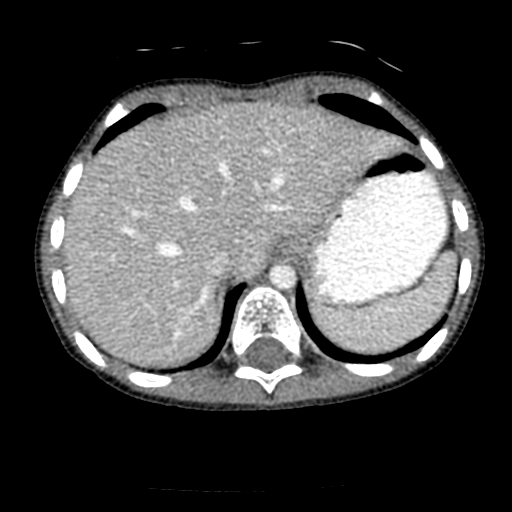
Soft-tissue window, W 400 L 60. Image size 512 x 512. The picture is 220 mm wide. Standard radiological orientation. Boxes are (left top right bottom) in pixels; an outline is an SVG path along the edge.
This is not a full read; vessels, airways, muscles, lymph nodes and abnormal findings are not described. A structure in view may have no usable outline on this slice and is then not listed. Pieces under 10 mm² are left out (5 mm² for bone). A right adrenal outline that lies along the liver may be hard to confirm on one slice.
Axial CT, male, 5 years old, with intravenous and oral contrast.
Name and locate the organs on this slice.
Liver at outline M229 102L312 105L396 136L408 145L384 150L365 162L347 180L313 227L278 237L267 249L264 268L231 283L224 292L219 323L212 339L192 359L163 367L134 363L103 346L80 320L72 304L66 273L65 235L76 189L96 157L130 132L158 120Z; about 96.9 cm² on this slice. Right lung at outline M147 105L156 106L157 109L108 139L106 138L108 131L114 125L135 110Z; outline M235 290H237L238 292L231 310L227 327L221 338V335L224 331L227 301L230 294Z; about 1.5 cm² on this slice. The spinal canal is at outline M267 339L274 340L279 343L285 353L284 363L272 369H263L255 366L250 360L249 356L252 347L257 342Z. Esophagus: (280 236 306 255). The left lung is at (298 297 314 331); outline M335 94L352 96L377 106L394 119L403 128L406 134L397 133L384 127L362 121L328 106L324 102V98L326 96Z; about 3.0 cm² on this slice. The stomach is at outline M394 150L414 152L430 168L445 198L449 218L447 237L422 278L411 287L360 304L322 302L312 293L304 259L308 235L366 165Z; about 29.5 cm² on this slice. Spleen at outline M448 250L455 254V273L449 298L438 318L408 341L386 351L360 352L340 345L318 325L311 310L312 303L345 308L387 300L416 287Z; about 12.1 cm² on this slice. Skeleton: (50 217 64 248); (52 270 66 303); (63 163 82 195); (74 332 104 366); (105 104 126 125); (128 372 170 387); outline M262 286L276 289L287 302L300 331L298 354L289 350L277 338L261 336L256 337L242 353L238 354L235 351L232 337L240 306L254 289Z; outline M289 364H294L300 368L301 371L299 373L289 375L280 379L274 385L270 392L257 380L250 378H241L235 374L240 367L245 366L258 369L264 373L270 374L275 370Z; (346 364 391 376); (369 92 381 103); (416 329 447 361); (420 137 443 168); (452 200 468 230); (459 258 471 293). Outer skin contour: outline M312 70L350 74L379 87L437 140L469 189L481 217L485 253L477 297L458 339L439 363L416 379L376 395L328 405L265 411H208L151 403L110 386L66 350L47 314L36 280L34 246L39 217L68 157L104 109L118 96L141 84L167 78L249 82Z.